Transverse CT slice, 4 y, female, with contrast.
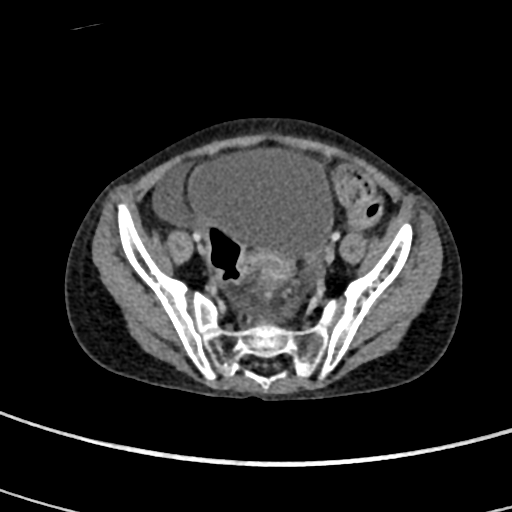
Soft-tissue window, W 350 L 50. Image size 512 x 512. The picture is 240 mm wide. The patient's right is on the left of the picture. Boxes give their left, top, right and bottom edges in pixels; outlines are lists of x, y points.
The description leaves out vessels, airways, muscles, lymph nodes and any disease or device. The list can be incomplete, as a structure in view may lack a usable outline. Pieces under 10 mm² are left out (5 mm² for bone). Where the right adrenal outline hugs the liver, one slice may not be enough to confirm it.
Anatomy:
| Organ or tissue | Where |
|---|---|
| Large intestine | outline (190, 161) (194, 162) (185, 177) (181, 192) (185, 205) (192, 213) (224, 228) (244, 243) (243, 278) (235, 286) (221, 286) (216, 283) (203, 236) (164, 219) (154, 211) (152, 195) (159, 180) (171, 169); outline (347, 161) (357, 164) (368, 174) (383, 198) (384, 208) (380, 221) (375, 226) (362, 231) (355, 231) (351, 227) (346, 210) (332, 185) (331, 171) |
| Urinary bladder | outline (256, 149) (280, 149) (310, 156) (318, 160) (324, 170) (332, 202) (331, 227) (305, 253) (285, 255) (255, 247) (229, 228) (204, 217) (190, 204) (188, 182) (196, 165) (220, 156) |
| Rectum | left=244, top=249, right=297, bottom=290 |
| Bones | outline (120, 205) (129, 212) (138, 237) (157, 268) (186, 287) (183, 294) (186, 312) (201, 339) (205, 333) (200, 331) (195, 313) (194, 295) (197, 292) (215, 307) (217, 326) (234, 332) (264, 327) (300, 332) (316, 326) (326, 306) (333, 301) (335, 308) (324, 326) (329, 343) (334, 328) (345, 313) (348, 286) (375, 267) (405, 224) (411, 228) (411, 241) (401, 269) (369, 307) (343, 354) (323, 375) (327, 349) (307, 375) (299, 374) (293, 357) (286, 351) (280, 351) (269, 357) (245, 352) (237, 360) (237, 368) (230, 376) (217, 370) (203, 345) (203, 355) (214, 375) (210, 379) (189, 355) (156, 293) (128, 259) (120, 237); outline (246, 372) (250, 372) (257, 376) (267, 379) (282, 372) (284, 372) (285, 375) (283, 377) (271, 381) (267, 389) (265, 390) (258, 381) (247, 375) |
| Skin surface | outline (255, 116) (299, 118) (345, 134) (415, 183) (443, 214) (461, 263) (461, 308) (447, 349) (421, 376) (391, 389) (332, 399) (281, 402) (223, 399) (155, 387) (123, 377) (96, 363) (77, 342) (66, 313) (64, 278) (72, 242) (95, 199) (121, 174) (172, 142) (217, 122) |